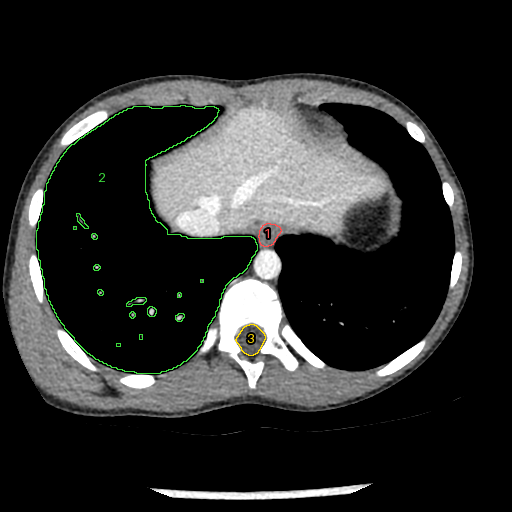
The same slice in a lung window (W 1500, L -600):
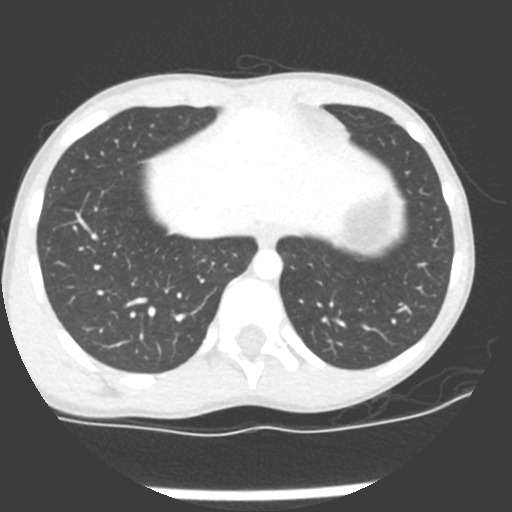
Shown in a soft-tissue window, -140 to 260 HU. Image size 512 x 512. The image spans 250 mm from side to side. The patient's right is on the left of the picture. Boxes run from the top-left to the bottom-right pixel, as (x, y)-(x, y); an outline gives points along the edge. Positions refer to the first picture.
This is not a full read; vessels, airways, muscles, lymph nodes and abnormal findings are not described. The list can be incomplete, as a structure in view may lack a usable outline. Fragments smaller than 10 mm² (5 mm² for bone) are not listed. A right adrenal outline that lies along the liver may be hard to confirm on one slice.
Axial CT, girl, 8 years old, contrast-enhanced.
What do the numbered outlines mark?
1: esophagus
2: right lung
3: spinal canal
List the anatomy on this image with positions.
Spinal canal: outline (249, 324) (256, 325) (265, 335) (265, 339) (260, 349) (257, 353) (253, 355) (248, 355) (244, 353) (235, 340) (242, 328)
Right lung: outline (180, 105) (195, 108) (214, 106) (219, 110) (206, 127) (145, 161) (145, 191) (151, 212) (168, 234) (188, 238) (251, 236) (257, 250) (247, 268) (225, 286) (201, 344) (186, 361) (160, 373) (124, 371) (87, 353) (64, 328) (48, 300) (36, 249) (36, 230) (44, 191) (66, 149) (115, 114) (133, 106) (161, 108); 84.7 cm²
Left lung: outline (326, 104) (350, 104) (382, 112) (418, 142) (439, 177) (453, 229) (449, 282) (435, 320) (416, 343) (392, 359) (366, 369) (335, 367) (311, 351) (292, 326) (278, 287) (283, 263) (276, 243) (283, 236) (314, 236) (339, 248) (360, 254) (377, 254) (397, 240) (404, 228) (404, 200) (390, 172) (377, 159) (351, 143) (344, 125) (323, 107); 59.4 cm²
Esophagus: (258, 223)-(281, 246)
Liver: outline (247, 107) (264, 107) (273, 111) (292, 125) (315, 150) (342, 151) (379, 171) (386, 181) (384, 191) (377, 197) (353, 203) (343, 214) (342, 228) (332, 235) (267, 219) (257, 219) (244, 229) (223, 234) (219, 220) (202, 208) (179, 213) (174, 219) (179, 229) (173, 231) (154, 204) (153, 170) (165, 158) (203, 142) (229, 113); 44.4 cm²
Bones: (28, 189)-(42, 225); outline (33, 255) (37, 260) (41, 275) (41, 301) (37, 298) (29, 274) (29, 260); outline (58, 330) (65, 332) (73, 340) (88, 358) (95, 368) (94, 370) (82, 365) (65, 350) (59, 340) (57, 334); outline (100, 111) (104, 111) (106, 113) (106, 117) (103, 120) (71, 142) (67, 144) (62, 144) (62, 138) (70, 128) (89, 115); (120, 375)-(154, 388); (202, 330)-(216, 351); outline (247, 279) (264, 283) (274, 291) (281, 310) (278, 335) (297, 362) (297, 366) (289, 370) (275, 355) (262, 353) (261, 349) (267, 336) (260, 325) (249, 322) (240, 326) (233, 337) (240, 349) (237, 356) (252, 364) (263, 363) (254, 387) (250, 387) (245, 371) (230, 353) (219, 349) (218, 346) (220, 312) (224, 297) (232, 286); outline (285, 326) (288, 326) (304, 346) (323, 363) (322, 367) (316, 367) (312, 365) (287, 341) (282, 335) (282, 330); outline (422, 341) (424, 342) (422, 349) (413, 359) (404, 366) (390, 374) (379, 375) (377, 373) (401, 354); (407, 122)-(424, 141); (443, 182)-(454, 205); (451, 252)-(462, 286)
Skin surface: outline (294, 73) (346, 77) (391, 95) (425, 126) (453, 173) (465, 202) (472, 267) (465, 299) (444, 336) (417, 367) (394, 384) (363, 400) (334, 409) (294, 411) (262, 405) (236, 405) (185, 417) (93, 417) (69, 413) (51, 404) (24, 363) (1, 301) (1, 259) (14, 209) (23, 182) (43, 147) (81, 106) (127, 82) (168, 75) (248, 79)